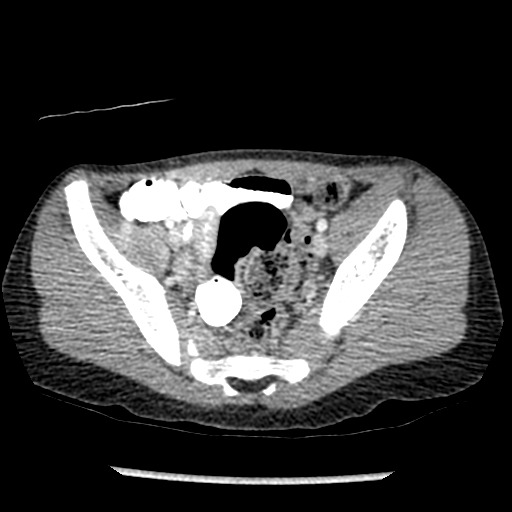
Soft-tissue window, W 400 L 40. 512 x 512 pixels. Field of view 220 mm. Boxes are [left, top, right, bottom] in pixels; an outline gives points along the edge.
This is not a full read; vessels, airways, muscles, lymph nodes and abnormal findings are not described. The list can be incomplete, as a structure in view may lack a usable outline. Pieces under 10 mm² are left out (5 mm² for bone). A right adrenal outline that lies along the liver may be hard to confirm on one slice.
Transverse CT slice, female, 4 years old, IV and oral contrast given.
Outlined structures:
The small intestine is at outline 252,174 290,180 294,187 293,202 288,209 264,199 243,199 226,205 215,216 206,269 234,285 241,296 241,304 229,321 212,326 202,318 195,296 172,279 171,261 180,248 174,235 168,229 160,231 128,219 120,210 120,198 133,183 149,177 197,182; about 19.2 cm² on this slice. Large intestine: outline 326,174 345,176 350,182 350,191 326,219 320,218 314,225 313,248 324,262 306,305 295,307 281,295 255,298 249,305 235,283 208,271 216,220 225,207 238,202 266,201 287,213 304,189; about 20.1 cm² on this slice. The rectum is at outline 271,300 277,300 282,303 287,311 285,328 278,342 272,347 254,352 232,350 228,346 228,343 240,318 258,304; about 4.1 cm² on this slice. The skeleton is at outline 80,180 87,184 94,215 110,243 128,262 153,276 162,286 167,308 179,335 179,360 182,362 179,365 168,362 147,342 122,298 102,275 98,275 99,270 81,248 71,222 65,192 72,182; [187, 340, 198, 355]; outline 235,356 256,356 275,360 300,358 307,363 309,370 304,377 295,382 290,382 274,373 252,379 227,375 224,380 236,393 234,395 227,395 222,384 205,383 190,373 191,362 196,358 216,362 219,360 225,361 228,357; [265, 387, 273, 394]; outline 397,199 403,204 406,213 406,235 397,261 367,301 346,321 347,324 330,334 319,322 324,300 336,271. Outer skin contour at outline 236,148 393,155 413,160 440,177 463,201 481,232 500,301 501,321 497,338 477,379 465,389 446,397 387,403 336,425 283,431 236,431 147,419 119,409 71,399 40,385 24,363 1,303 1,269 24,222 50,182 63,171 81,164 127,164.